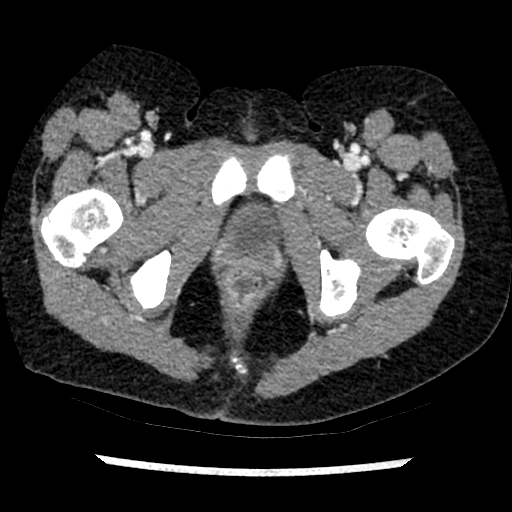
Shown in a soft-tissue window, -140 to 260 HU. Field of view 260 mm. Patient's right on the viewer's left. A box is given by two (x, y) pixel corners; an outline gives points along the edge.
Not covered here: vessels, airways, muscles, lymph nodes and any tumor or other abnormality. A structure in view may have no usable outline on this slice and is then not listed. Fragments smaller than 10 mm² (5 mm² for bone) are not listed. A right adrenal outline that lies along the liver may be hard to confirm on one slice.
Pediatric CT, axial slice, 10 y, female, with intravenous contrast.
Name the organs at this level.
Right proximal femur, rectum, urinary bladder and left proximal femur.
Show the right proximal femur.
Outline (89, 188) (97, 188) (113, 197) (121, 209) (123, 221) (117, 231) (91, 251) (79, 268) (68, 268) (57, 261) (46, 247) (40, 233) (40, 225) (62, 198).
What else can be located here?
- Rectum: outline (233, 265) (242, 265) (252, 268) (256, 270) (261, 277) (261, 287) (258, 293) (247, 305) (243, 307) (235, 307) (231, 305) (225, 295) (222, 286) (222, 273) (226, 268)
- Urinary bladder: outline (255, 201) (269, 205) (275, 212) (278, 223) (277, 243) (272, 249) (260, 255) (252, 257) (233, 256) (224, 246) (224, 229) (230, 216) (237, 209)
- Left proximal femur: outline (394, 207) (428, 213) (454, 238) (449, 263) (435, 281) (428, 284) (417, 282) (417, 264) (414, 260) (386, 259) (376, 255) (368, 247) (365, 229) (369, 221) (382, 210)
- Other bones: outline (164, 250) (166, 250) (171, 257) (164, 297) (156, 306) (144, 308) (133, 294) (130, 279) (145, 262); outline (231, 157) (234, 157) (240, 163) (246, 176) (246, 185) (241, 192) (236, 193) (220, 204) (217, 204) (214, 202) (212, 198) (212, 184) (222, 164); outline (275, 155) (287, 156) (290, 167) (290, 174) (294, 185) (294, 193) (284, 201) (278, 201) (274, 199) (267, 193) (261, 191) (257, 185) (257, 175) (262, 166) (269, 158); outline (322, 250) (326, 250) (334, 260) (352, 260) (357, 264) (360, 270) (356, 281) (355, 300) (347, 311) (334, 316) (326, 315) (319, 307) (322, 287) (319, 255)
- Outer skin contour: outline (115, 46) (133, 46) (167, 56) (186, 67) (205, 87) (212, 89) (246, 87) (297, 92) (326, 73) (362, 65) (406, 66) (437, 78) (457, 99) (479, 133) (510, 211) (510, 300) (492, 334) (463, 361) (408, 393) (358, 413) (299, 427) (256, 427) (197, 419) (169, 409) (59, 383) (30, 368) (20, 353) (1, 300) (1, 211) (22, 153) (48, 107) (87, 64)